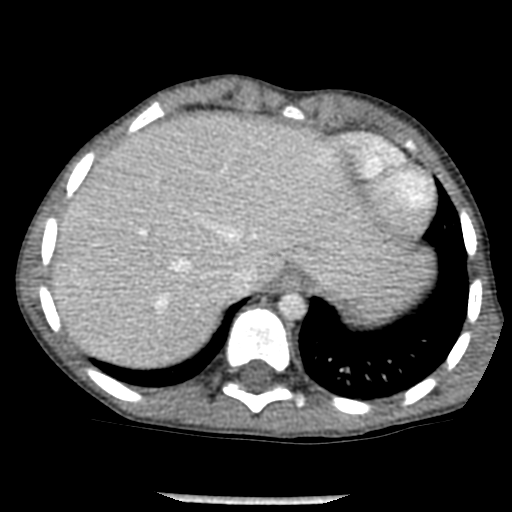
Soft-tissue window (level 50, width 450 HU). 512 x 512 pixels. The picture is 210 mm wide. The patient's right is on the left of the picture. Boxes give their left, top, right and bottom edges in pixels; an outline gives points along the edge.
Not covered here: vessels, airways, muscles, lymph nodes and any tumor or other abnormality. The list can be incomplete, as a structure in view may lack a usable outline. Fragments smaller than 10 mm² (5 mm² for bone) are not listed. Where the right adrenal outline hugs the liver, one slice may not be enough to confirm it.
CT, axial slice, boy aged 6, with intravenous and oral contrast.
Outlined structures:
Spinal canal: left=240, top=361, right=272, bottom=391. Right lung at outline (222, 325) (227, 327) (227, 334) (219, 351) (200, 372) (181, 382) (163, 386) (137, 385) (115, 377) (101, 366) (101, 364) (110, 364) (133, 370) (157, 370) (172, 367) (194, 356); 3.7 cm². Left lung at outline (444, 199) (452, 206) (459, 222) (467, 283) (465, 314) (447, 354) (424, 376) (403, 386) (394, 385) (384, 372) (374, 377) (364, 373) (361, 379) (357, 379) (352, 362) (346, 357) (330, 384) (313, 377) (302, 358) (300, 333) (315, 299) (327, 305) (344, 332) (357, 338) (395, 330) (426, 309) (439, 287) (441, 275) (440, 254) (430, 232) (440, 202); 19.0 cm². The heart is at outline (344, 127) (371, 132) (394, 142) (418, 158) (428, 170) (435, 186) (435, 205) (423, 235) (413, 243) (396, 246) (387, 242) (368, 217) (328, 141) (327, 136) (332, 129); 13.3 cm². The esophagus is at left=281, top=271, right=304, bottom=288. Liver at outline (200, 113) (244, 115) (314, 132) (325, 143) (359, 208) (383, 243) (397, 249) (423, 245) (431, 250) (433, 258) (416, 264) (400, 278) (353, 298) (329, 292) (295, 263) (286, 262) (268, 284) (228, 304) (204, 343) (181, 361) (159, 367) (136, 367) (114, 363) (90, 353) (66, 329) (54, 294) (54, 255) (66, 212) (88, 175) (123, 141) (162, 120); 98.5 cm². Spleen: outline (428, 262) (431, 262) (433, 265) (433, 278) (430, 285) (411, 306) (400, 314) (376, 324) (355, 323) (344, 315) (342, 311) (344, 306) (387, 289); 4.3 cm². Bones: left=39, top=287, right=59, bottom=331; left=41, top=218, right=57, bottom=264; left=67, top=153, right=93, bottom=197; outline (88, 370) (99, 372) (115, 380) (138, 394) (140, 396) (140, 399) (137, 401) (129, 401) (120, 399) (112, 395) (99, 386) (91, 378) (88, 373); left=129, top=102, right=163, bottom=132; outline (229, 384) (235, 384) (240, 390) (243, 390) (247, 393) (254, 395) (259, 395) (280, 387) (286, 389) (291, 394) (291, 397) (287, 399) (278, 399) (268, 402) (259, 411) (254, 412) (239, 399) (228, 395) (224, 392) (223, 389); outline (257, 308) (273, 314) (285, 331) (288, 345) (288, 362) (281, 370) (277, 370) (261, 358) (253, 358) (235, 366) (228, 359) (229, 340) (236, 320) (244, 312); left=284, top=106, right=303, bottom=119; left=298, top=398, right=302, bottom=405; left=334, top=397, right=369, bottom=414; left=404, top=378, right=435, bottom=404; left=406, top=141, right=413, bottom=148; left=447, top=333, right=469, bottom=369; left=461, top=211, right=476, bottom=254; left=468, top=280, right=481, bottom=321. The skin surface is at outline (224, 74) (248, 76) (288, 88) (345, 89) (377, 97) (417, 120) (448, 154) (474, 201) (485, 229) (501, 314) (499, 332) (489, 359) (472, 391) (459, 406) (443, 415) (343, 441) (269, 441) (181, 434) (137, 423) (108, 408) (70, 378) (36, 340) (18, 303) (16, 266) (30, 222) (56, 177) (88, 140) (144, 99) (174, 84).